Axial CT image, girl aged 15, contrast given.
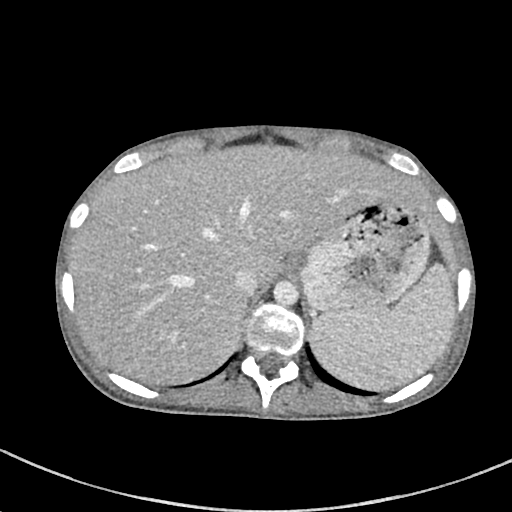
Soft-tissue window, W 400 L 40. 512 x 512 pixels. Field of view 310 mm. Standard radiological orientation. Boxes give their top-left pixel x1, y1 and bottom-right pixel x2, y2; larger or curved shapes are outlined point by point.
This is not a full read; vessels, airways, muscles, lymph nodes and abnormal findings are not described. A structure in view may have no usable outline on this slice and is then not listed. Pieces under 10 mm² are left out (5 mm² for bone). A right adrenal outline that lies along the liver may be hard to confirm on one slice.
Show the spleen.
Outline [437, 263, 443, 266, 452, 287, 455, 317, 443, 352, 427, 370, 395, 388, 375, 391, 346, 383, 319, 363, 309, 340, 310, 328, 317, 317, 338, 311, 391, 309].
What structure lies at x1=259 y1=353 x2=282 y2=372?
Vertebral canal.
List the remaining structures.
- Left lung: x1=318 y1=371 x2=330 y2=382
- Esophagus: x1=280 y1=256 x2=300 y2=280
- Liver: outline [257, 143, 356, 156, 385, 164, 413, 178, 428, 192, 445, 223, 455, 260, 454, 274, 432, 231, 414, 208, 388, 197, 361, 201, 346, 209, 314, 234, 298, 253, 284, 261, 279, 272, 248, 306, 244, 315, 244, 336, 239, 347, 207, 374, 180, 385, 155, 386, 99, 363, 87, 350, 76, 325, 75, 280, 69, 263, 70, 239, 87, 220, 97, 191, 107, 181, 153, 162]
- Stomach: outline [380, 199, 397, 200, 409, 206, 426, 224, 430, 243, 424, 271, 389, 306, 327, 311, 312, 309, 304, 302, 299, 283, 305, 246, 352, 207]
- Bone: x1=62 y1=274 x2=73 y2=308; x1=70 y1=204 x2=87 y2=227; outline [112, 374, 116, 374, 133, 381, 155, 392, 156, 394, 153, 397, 144, 397, 132, 393, 116, 384, 110, 378, 110, 375]; x1=115 y1=154 x2=141 y2=172; outline [248, 357, 251, 357, 254, 360, 260, 374, 268, 380, 277, 378, 280, 374, 280, 370, 290, 362, 294, 363, 297, 367, 297, 374, 295, 377, 280, 384, 272, 392, 269, 402, 266, 406, 264, 406, 262, 403, 262, 395, 257, 382, 251, 376, 245, 373, 242, 369, 242, 364]; outline [266, 304, 280, 306, 287, 311, 293, 313, 300, 319, 303, 326, 303, 333, 301, 337, 301, 344, 295, 352, 286, 355, 278, 351, 262, 351, 257, 347, 258, 343, 272, 343, 280, 348, 287, 350, 296, 342, 299, 337, 287, 331, 268, 327, 266, 325, 266, 319, 272, 314, 267, 311, 264, 311, 259, 315, 255, 313, 259, 308]; outline [427, 375, 431, 376, 431, 379, 420, 390, 403, 399, 397, 401, 387, 401, 387, 398, 390, 396]; x1=391 y1=154 x2=417 y2=173; x1=437 y1=199 x2=455 y2=221; x1=458 y1=270 x2=469 y2=307
- Body surface (skin): outline [246, 124, 339, 128, 391, 142, 410, 152, 451, 197, 463, 220, 471, 251, 475, 305, 463, 359, 453, 376, 432, 396, 392, 413, 356, 419, 291, 421, 189, 415, 125, 405, 101, 392, 82, 373, 60, 329, 55, 291, 58, 248, 72, 206, 115, 158, 142, 142, 186, 129]